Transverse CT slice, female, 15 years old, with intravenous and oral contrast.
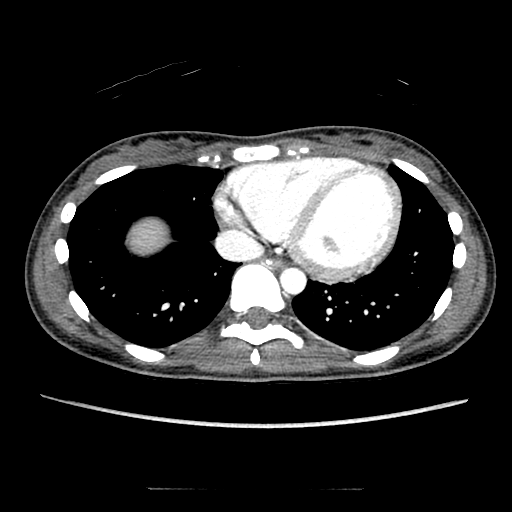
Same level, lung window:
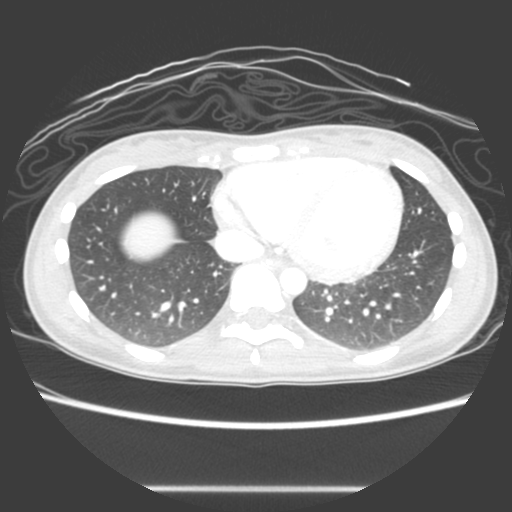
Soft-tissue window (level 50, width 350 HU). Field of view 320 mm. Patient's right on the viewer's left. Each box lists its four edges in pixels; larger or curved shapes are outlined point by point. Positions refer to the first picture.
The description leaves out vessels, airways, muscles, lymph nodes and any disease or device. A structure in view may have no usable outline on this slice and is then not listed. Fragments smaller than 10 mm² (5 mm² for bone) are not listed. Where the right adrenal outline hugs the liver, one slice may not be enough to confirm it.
Anatomy:
- Spinal canal: outline (254, 306) (261, 306) (265, 308) (269, 311) (271, 315) (269, 321) (259, 329) (254, 329) (250, 327) (244, 319) (244, 313)
- Right lung: outline (176, 161) (205, 164) (223, 170) (224, 177) (213, 198) (219, 228) (215, 247) (221, 256) (238, 265) (231, 280) (228, 300) (215, 323) (189, 339) (158, 349) (120, 339) (95, 321) (68, 279) (69, 251) (65, 234) (77, 206) (96, 187) (144, 166) with a hole (148, 220) (162, 226) (164, 239) (151, 250) (139, 251) (132, 245) (131, 236) (139, 224)
- Left lung: outline (392, 166) (421, 183) (444, 212) (453, 243) (451, 267) (433, 308) (416, 327) (380, 345) (344, 345) (310, 328) (296, 314) (292, 302) (309, 282) (326, 286) (354, 285) (374, 272) (392, 252) (404, 210) (402, 191) (390, 172) with a hole (326, 287) (332, 295) (330, 302) (322, 295) with a hole (334, 305) (337, 307) (326, 322) (324, 310)
- Heart: outline (320, 156) (348, 157) (377, 167) (392, 177) (399, 190) (401, 216) (391, 248) (374, 267) (354, 279) (315, 279) (284, 249) (222, 222) (214, 210) (214, 193) (232, 169) (259, 162)
- Esophagus: outline (267, 255) (280, 256) (283, 260) (283, 265) (279, 269) (272, 269) (262, 265) (261, 260) (263, 257)
- Right breast: outline (157, 131) (180, 134) (197, 140) (199, 143) (182, 151) (122, 159) (103, 167) (77, 185) (75, 184) (85, 164) (101, 149) (125, 138)
- Left breast: outline (342, 128) (378, 129) (401, 135) (416, 142) (444, 167) (448, 176) (448, 184) (446, 186) (439, 184) (420, 166) (396, 155) (314, 139) (314, 136) (318, 134)
- Liver: outline (148, 216) (158, 217) (165, 223) (169, 231) (169, 241) (150, 253) (137, 254) (132, 252) (127, 247) (126, 237) (132, 226) (138, 220)
- Bones: outline (60, 239) (62, 239) (66, 243) (68, 250) (68, 256) (63, 262) (60, 262) (58, 260) (55, 253) (55, 245) (57, 241); left=61, top=203, right=75, bottom=221; outline (72, 292) (74, 292) (81, 299) (87, 308) (87, 319) (82, 318) (75, 311) (70, 303) (69, 297); outline (123, 166) (131, 166) (132, 169) (114, 179) (102, 183) (97, 182) (98, 178) (101, 175) (110, 170); outline (128, 345) (135, 345) (154, 350) (159, 352) (162, 355) (162, 357) (156, 361) (142, 360) (128, 351); outline (243, 322) (255, 330) (264, 328) (268, 325) (278, 324) (300, 338) (302, 344) (301, 346) (296, 347) (288, 339) (282, 337) (273, 338) (258, 344) (253, 344) (239, 337) (223, 335) (222, 331) (228, 326); outline (250, 264) (257, 264) (263, 267) (272, 275) (277, 283) (283, 301) (283, 306) (277, 311) (270, 311) (257, 305) (252, 306) (245, 311) (236, 311) (231, 307) (230, 301) (234, 276) (241, 268); outline (259, 146) (274, 146) (277, 149) (277, 153) (268, 159) (256, 159) (250, 161) (241, 161) (234, 156) (234, 152) (238, 148) (252, 148); left=250, top=350, right=259, bottom=363; outline (391, 347) (397, 348) (396, 353) (390, 358) (379, 363) (362, 364) (355, 361) (355, 358) (357, 356); outline (396, 160) (407, 162) (416, 167) (425, 175) (427, 179) (425, 181) (417, 179) (399, 167) (396, 164); outline (448, 289) (451, 291) (451, 298) (449, 303) (441, 314) (438, 317) (435, 317) (434, 309) (436, 304) (443, 293); left=448, top=212, right=461, bottom=233; left=453, top=244, right=465, bottom=267
- Skin surface: outline (328, 125) (378, 128) (413, 140) (444, 166) (479, 215) (493, 251) (495, 292) (481, 325) (454, 352) (408, 373) (366, 381) (169, 381) (139, 377) (94, 363) (61, 345) (39, 323) (30, 307) (24, 282) (28, 244) (52, 194) (90, 155) (117, 140) (147, 132) (196, 130) (255, 136)